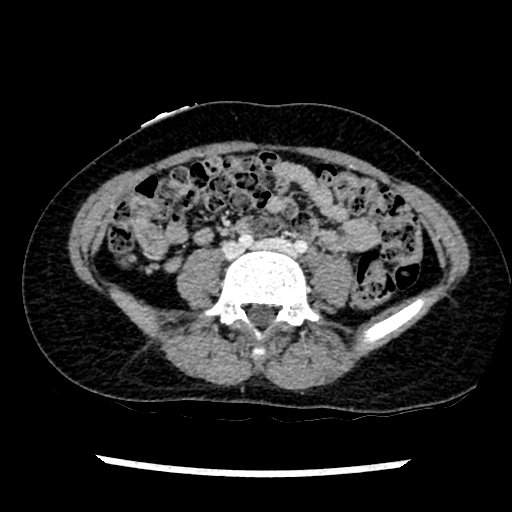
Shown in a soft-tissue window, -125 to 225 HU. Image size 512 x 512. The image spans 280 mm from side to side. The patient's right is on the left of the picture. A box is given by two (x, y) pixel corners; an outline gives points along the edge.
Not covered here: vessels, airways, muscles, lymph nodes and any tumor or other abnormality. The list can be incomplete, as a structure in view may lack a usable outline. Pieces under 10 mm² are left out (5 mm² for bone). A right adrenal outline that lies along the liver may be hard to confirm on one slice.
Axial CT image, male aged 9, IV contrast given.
Outlined structures:
| Label | Position |
|---|---|
| Small bowel | outline (259, 150) (274, 151) (290, 163) (308, 167) (312, 176) (328, 188) (339, 206) (354, 217) (365, 216) (374, 223) (379, 232) (378, 242) (359, 252) (343, 253) (320, 247) (290, 227) (259, 237) (249, 232) (237, 232) (235, 222) (238, 216) (231, 209) (225, 208) (213, 214) (197, 206) (187, 214) (187, 227) (191, 232) (208, 226) (213, 231) (213, 239) (203, 244) (194, 240) (177, 242) (162, 258) (153, 259) (143, 253) (130, 226) (110, 219) (117, 201) (147, 174) (154, 172) (162, 177) (182, 163); (131, 252)-(137, 262); (164, 255)-(183, 271) |
| Large bowel | outline (109, 224) (118, 224) (125, 226) (130, 229) (134, 234) (135, 240) (129, 255) (131, 266) (128, 268) (122, 268) (116, 262) (110, 252) (107, 239) (107, 227); outline (316, 160) (329, 160) (342, 169) (377, 178) (399, 192) (415, 209) (423, 227) (422, 270) (415, 285) (364, 310) (351, 305) (349, 292) (354, 262) (380, 242) (382, 233) (370, 216) (354, 215) (336, 201) (330, 188) (312, 173) (311, 165) |
| Bone | outline (255, 252) (279, 253) (299, 264) (305, 281) (305, 300) (317, 315) (316, 320) (305, 317) (300, 324) (292, 325) (285, 320) (276, 320) (283, 308) (281, 304) (257, 302) (240, 304) (247, 321) (235, 319) (228, 324) (221, 321) (222, 316) (219, 313) (206, 313) (220, 299) (227, 271) (232, 264) (241, 256); (254, 349)-(262, 353); outline (418, 300) (421, 300) (422, 304) (417, 312) (409, 319) (395, 329) (377, 339) (371, 341) (367, 338) (367, 331) (375, 324) (387, 319) |
| Body surface (skin) | outline (215, 101) (320, 103) (363, 114) (408, 143) (472, 204) (493, 232) (510, 264) (510, 298) (491, 354) (469, 392) (435, 407) (378, 416) (209, 401) (131, 402) (83, 389) (51, 364) (32, 335) (22, 296) (24, 257) (43, 210) (78, 171) (150, 119) (177, 108) |